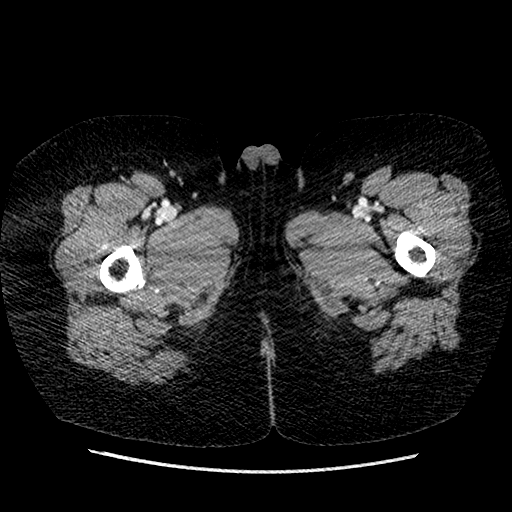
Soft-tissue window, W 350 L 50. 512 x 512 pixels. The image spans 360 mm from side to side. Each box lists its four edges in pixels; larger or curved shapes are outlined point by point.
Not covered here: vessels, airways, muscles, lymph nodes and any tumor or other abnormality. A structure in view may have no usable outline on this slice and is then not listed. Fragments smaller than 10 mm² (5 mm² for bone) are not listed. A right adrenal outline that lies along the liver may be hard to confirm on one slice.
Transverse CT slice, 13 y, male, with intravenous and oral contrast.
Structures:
[{"structure": "gonad", "location": ["left=242, top=144, right=279, bottom=168"], "area": "area 3.3 cm²"},
{"structure": "bone", "location": ["left=99, top=245, right=144, bottom=292", "left=395, top=231, right=436, bottom=276"]},
{"structure": "body surface (skin)", "location": ["outline (410, 113) (448, 116) (477, 131) (493, 162) (510, 217) (510, 294) (499, 332) (479, 379) (449, 420) (401, 439) (379, 443) (309, 446) (273, 433) (249, 445) (191, 449) (111, 437) (68, 423) (54, 412) (24, 363) (1, 295) (1, 217) (16, 168) (30, 151) (62, 130) (91, 118) (163, 114) (188, 118) (209, 129) (228, 163) (235, 161) (247, 145) (262, 146) (265, 142) (272, 143) (287, 160) (295, 161) (311, 140) (332, 124) (352, 118)"]}]